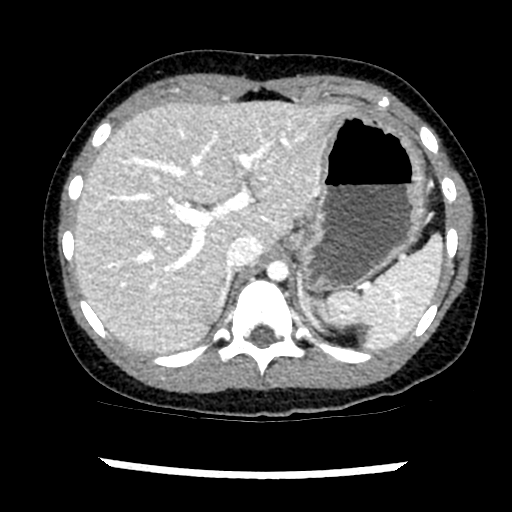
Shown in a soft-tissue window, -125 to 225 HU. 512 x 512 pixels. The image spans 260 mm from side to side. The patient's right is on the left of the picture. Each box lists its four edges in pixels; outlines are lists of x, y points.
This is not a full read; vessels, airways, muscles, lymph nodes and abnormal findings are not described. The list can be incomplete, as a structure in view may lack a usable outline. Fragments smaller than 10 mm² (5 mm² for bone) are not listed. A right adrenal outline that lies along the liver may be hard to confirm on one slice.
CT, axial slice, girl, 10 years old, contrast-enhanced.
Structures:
Vertebral canal: left=251, top=325, right=274, bottom=347
Liver: outline (250, 102) (348, 105) (354, 108) (329, 123) (321, 143) (309, 200) (290, 230) (267, 250) (252, 233) (237, 235) (227, 246) (221, 286) (203, 338) (191, 347) (168, 352) (146, 351) (128, 345) (108, 329) (94, 310) (82, 290) (76, 270) (78, 209) (96, 159) (130, 119) (149, 108) (166, 104); area 112.5 cm²
Spleen: outline (435, 233) (440, 235) (441, 240) (441, 267) (436, 290) (419, 319) (397, 341) (380, 349) (368, 349) (365, 339) (369, 323) (348, 323) (341, 327) (320, 317) (318, 308) (325, 298) (339, 291) (359, 296) (364, 294) (384, 272) (420, 251); area 17.0 cm²
Stomach: outline (355, 111) (399, 128) (417, 145) (426, 176) (423, 222) (415, 241) (370, 277) (348, 287) (314, 291) (306, 283) (300, 255) (312, 233) (318, 211) (330, 126) (337, 117); area 41.4 cm²
Pancreas: left=287, top=232, right=303, bottom=249
Right adrenal: outline (230, 267) (237, 268) (229, 287) (222, 312) (219, 317) (214, 321) (213, 313) (222, 290) (226, 271); area 1.2 cm²
Left adrenal: outline (299, 269) (301, 269) (302, 271) (302, 286) (310, 302) (312, 314) (322, 326) (324, 332) (321, 332) (314, 327) (301, 308) (297, 293) (296, 281) (297, 271); area 1.3 cm²
Bone: left=62, top=231, right=74, bottom=259; left=68, top=176, right=83, bottom=199; left=80, top=301, right=105, bottom=336; left=92, top=124, right=110, bottom=146; outline (203, 346) (205, 346) (205, 348) (202, 352) (195, 359) (184, 366) (169, 367) (160, 365) (155, 362) (155, 360) (158, 357) (173, 355); left=214, top=328, right=229, bottom=339; outline (253, 282) (268, 282) (279, 290) (290, 311) (291, 332) (289, 336) (294, 345) (303, 352) (297, 357) (275, 356) (262, 372) (254, 358) (247, 353) (238, 353) (224, 360) (219, 353) (233, 340) (231, 317) (242, 290) with a hole (261, 321) (277, 330) (284, 340) (263, 349) (245, 341) (242, 337) (243, 333); left=296, top=327, right=310, bottom=337; outline (320, 344) (325, 344) (332, 347) (338, 347) (342, 349) (348, 349) (355, 352) (368, 354) (369, 358) (362, 362) (345, 362) (335, 358) (324, 351) (320, 347); left=378, top=97, right=388, bottom=106; left=415, top=305, right=436, bottom=335; left=420, top=127, right=437, bottom=152; left=441, top=178, right=456, bottom=201; left=446, top=229, right=457, bottom=256
Body surface (skin): outline (200, 49) (319, 54) (374, 64) (409, 83) (446, 123) (475, 170) (483, 193) (487, 221) (486, 265) (477, 317) (467, 345) (448, 367) (395, 395) (335, 411) (284, 417) (227, 417) (154, 407) (108, 389) (83, 368) (64, 335) (46, 277) (42, 230) (50, 182) (78, 129) (117, 85) (154, 60)